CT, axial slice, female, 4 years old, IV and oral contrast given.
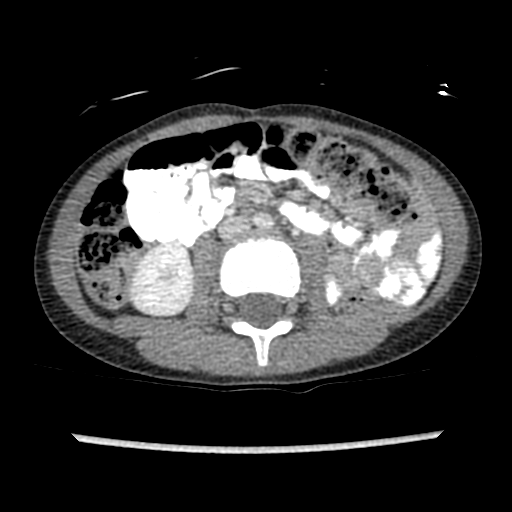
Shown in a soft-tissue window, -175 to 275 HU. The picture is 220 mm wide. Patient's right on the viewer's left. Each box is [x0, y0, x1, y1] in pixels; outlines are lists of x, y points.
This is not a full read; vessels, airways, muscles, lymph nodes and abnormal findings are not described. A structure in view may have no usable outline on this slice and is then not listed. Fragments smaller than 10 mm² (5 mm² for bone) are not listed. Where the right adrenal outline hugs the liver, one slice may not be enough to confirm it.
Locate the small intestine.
Outline 245,120 256,120 261,124 261,142 255,153 260,165 278,171 305,171 316,184 325,186 363,226 375,229 394,227 399,232 402,245 411,250 423,245 439,226 443,240 442,260 419,303 396,303 367,285 358,284 348,289 337,304 331,304 324,291 326,247 314,235 276,213 249,211 226,216 214,228 204,231 191,246 180,240 151,243 134,229 128,214 129,190 123,173 125,160 133,149 158,138.
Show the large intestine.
Outline 117,168 122,169 126,186 128,221 145,242 145,251 129,277 128,305 118,311 107,311 95,306 84,292 76,272 74,250 78,222 88,197 98,181; outline 271,122 289,122 341,134 396,161 413,177 431,202 436,215 433,233 420,245 405,245 399,228 389,224 370,227 362,223 325,183 317,181 306,169 273,168 260,163 258,151 263,144 264,128; [343, 288, 370, 313].
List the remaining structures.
- Right kidney: outline 165,242 182,244 187,252 193,274 191,296 185,307 174,315 148,315 133,306 130,299 130,283 143,256 153,247
- Bones: outline 268,237 284,242 294,253 299,267 298,290 292,297 261,291 238,296 226,293 220,285 220,269 226,252 237,243 249,238 257,240; outline 281,320 288,320 291,322 292,326 285,333 276,335 270,340 267,351 267,362 265,365 260,365 258,363 257,353 253,339 249,335 235,332 231,326 234,322 244,321 255,328 267,329 276,322
- Skin surface: outline 206,103 244,109 280,104 322,106 387,128 415,142 441,161 466,191 481,235 477,281 456,318 427,344 396,361 360,373 293,385 194,385 153,378 104,363 65,338 44,311 34,275 38,233 54,196 86,159 109,142 169,112